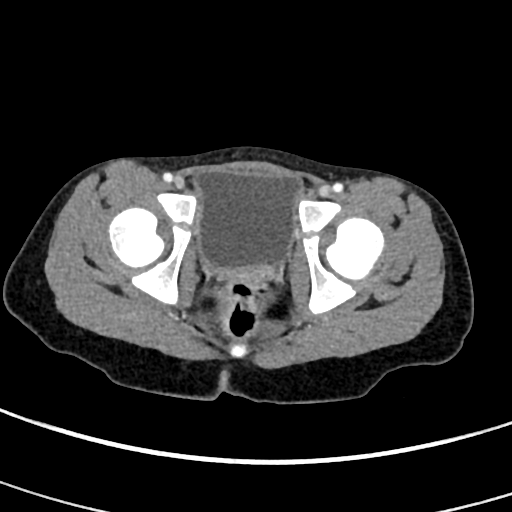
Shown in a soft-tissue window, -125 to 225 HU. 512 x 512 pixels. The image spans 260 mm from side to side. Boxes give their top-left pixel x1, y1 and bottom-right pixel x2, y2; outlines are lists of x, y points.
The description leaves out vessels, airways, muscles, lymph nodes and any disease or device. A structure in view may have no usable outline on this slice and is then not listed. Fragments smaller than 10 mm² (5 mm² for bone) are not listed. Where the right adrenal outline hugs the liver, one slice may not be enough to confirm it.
CT, axial slice, 5 y, female, with contrast.
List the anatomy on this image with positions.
| Organ or tissue | Where |
|---|---|
| Right femoral head | outline [129, 208, 142, 208, 153, 214, 158, 221, 158, 232, 163, 240, 161, 254, 151, 263, 140, 267, 126, 265, 120, 260, 114, 251, 109, 235, 110, 224, 114, 217]; 6.6 cm² |
| Urinary bladder | outline [204, 170, 284, 174, 300, 178, 303, 186, 295, 207, 293, 243, 283, 264, 222, 272, 207, 263, 197, 238, 201, 201, 194, 179, 198, 172]; 24.1 cm² |
| Rectum | outline [228, 279, 260, 280, 266, 282, 271, 288, 271, 298, 262, 316, 259, 329, 251, 339, 246, 341, 231, 338, 225, 332, 220, 320, 219, 300, 224, 283]; 6.8 cm² |
| Uterus and cervix | x1=237 y1=270 x2=273 y2=279 |
| Left femoral head | outline [356, 217, 375, 224, 383, 234, 384, 245, 369, 273, 362, 279, 353, 280, 334, 270, 326, 258, 326, 250, 336, 241, 338, 225, 345, 220]; 6.9 cm² |
| Other bones | outline [174, 226, 184, 231, 188, 231, 190, 237, 177, 271, 177, 298, 174, 303, 167, 303, 137, 287, 132, 282, 132, 278, 150, 270, 159, 263, 164, 262, 170, 256, 174, 245]; x1=157 y1=194 x2=195 y2=223; x1=232 y1=346 x2=244 y2=355; x1=299 y1=201 x2=340 y2=231; outline [313, 236, 318, 237, 317, 254, 322, 267, 339, 280, 349, 285, 355, 292, 351, 297, 336, 306, 318, 313, 314, 313, 309, 307, 312, 280, 303, 243, 305, 238, 309, 239] |
| Skin surface | outline [235, 146, 272, 148, 329, 164, 385, 172, 430, 193, 452, 220, 471, 275, 473, 318, 459, 350, 441, 363, 394, 371, 366, 394, 345, 401, 283, 405, 236, 397, 181, 399, 138, 391, 113, 382, 82, 361, 45, 345, 1, 304, 2, 277, 46, 205, 74, 175, 114, 158, 179, 156] |